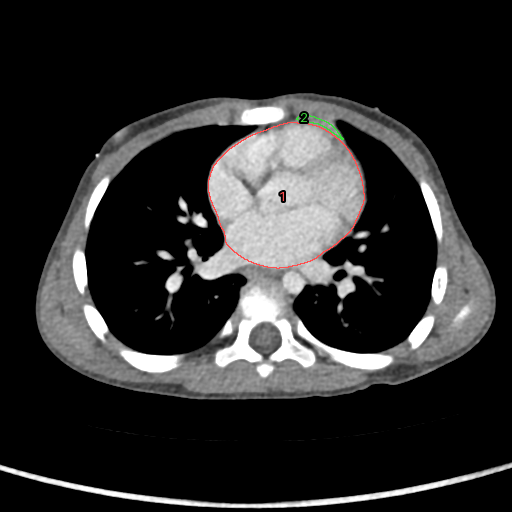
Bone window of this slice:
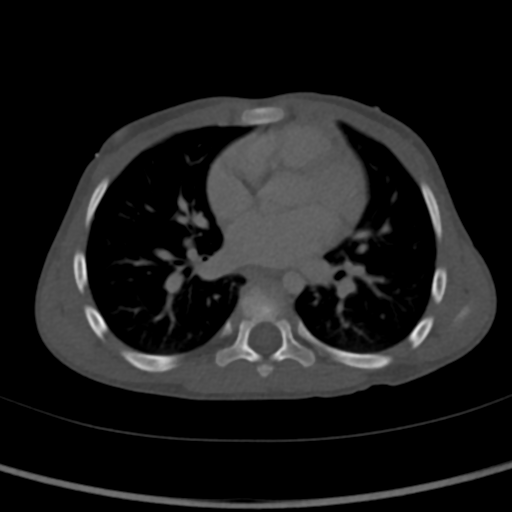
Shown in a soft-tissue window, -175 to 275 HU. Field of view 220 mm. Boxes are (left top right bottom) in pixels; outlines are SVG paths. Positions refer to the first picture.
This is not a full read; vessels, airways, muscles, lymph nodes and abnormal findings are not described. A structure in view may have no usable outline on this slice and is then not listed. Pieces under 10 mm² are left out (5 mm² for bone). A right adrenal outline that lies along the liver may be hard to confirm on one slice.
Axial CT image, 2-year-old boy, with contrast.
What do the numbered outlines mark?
1: heart
2: thymus
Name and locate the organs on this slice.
- Right lung: outline M204 126H243L249 130L229 143L215 157L207 172L205 192L223 238L221 246L205 257L199 253L192 238L187 237L183 241L186 249L183 261H176L177 258L165 249L155 251L160 259L173 264L163 284L167 292L165 306L167 309L170 307L186 277L212 281L239 275L244 282L238 289L233 310L205 343L188 351L147 353L124 343L111 331L92 297L86 264L90 227L108 187L137 155L173 134Z with a hole M180 195L191 210L204 215L208 221L207 228L184 225L175 219Z
- Heart: outline M287 122L319 126L346 146L361 176L364 200L353 227L336 244L310 261L276 268L248 261L226 244L210 200L208 179L213 165L229 148L252 134Z
- Spinal canal: (251 324 279 352)
- Esophagus: (251 266 280 278)
- Left lung: outline M343 124L379 142L399 161L419 188L435 238V262L425 309L400 341L377 351H352L324 342L306 326L294 305L306 287L313 292L314 304L320 297L316 289L320 286L330 288L337 299L335 313L341 326L348 328L351 323L342 312L346 299L358 289L357 279L377 296L383 294L375 284H382L385 278L370 274L362 263L347 256L338 263L326 258L330 251L345 241L357 242L355 251L362 254L375 236L391 229L387 221L375 232L357 227L370 198L368 176L362 160L341 128Z
- Thymus: outline M302 114L314 116L328 122L337 130L343 139H341L328 129L317 123L300 121L296 119L299 115Z
- Bones: (73 250 86 292); (84 305 107 339); (85 178 108 226); (121 350 177 372); outline M255 287L277 302L279 313L275 318L286 320L290 325L293 338L313 353L314 361L311 365L305 367L291 358L281 361L271 359V356L281 346L282 337L278 327L271 321L265 320L258 322L250 330L248 336V345L260 355L261 359L259 361L250 362L240 358L223 366L216 363V354L225 348H229L235 342L239 324L246 318L242 310L241 300Z; (241 107 283 123); (257 364 273 376); outline M298 321L301 322L305 329L316 340L325 346L356 354H380L389 356L391 357V361L387 365L375 369H363L346 365L334 359L331 354L323 348L299 334L297 329Z; (409 316 433 348); (421 182 442 238); (432 267 447 303)
- Skin surface: outline M291 93L325 94L364 104L400 122L425 145L493 285V316L478 342L449 363L407 381L340 395L291 399H196L136 391L88 377L60 360L45 343L38 327L37 289L46 258L78 184L103 145L125 126L189 102L217 97L263 98Z